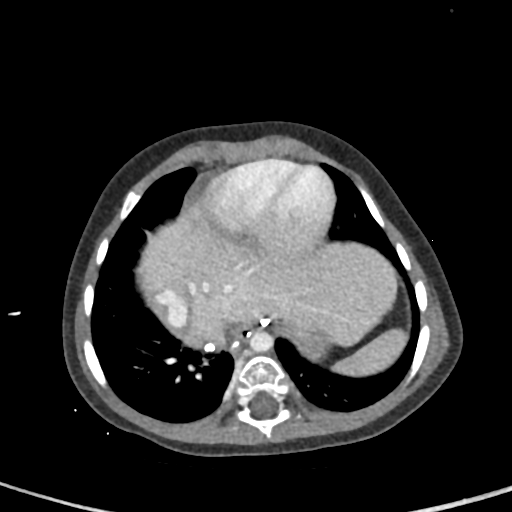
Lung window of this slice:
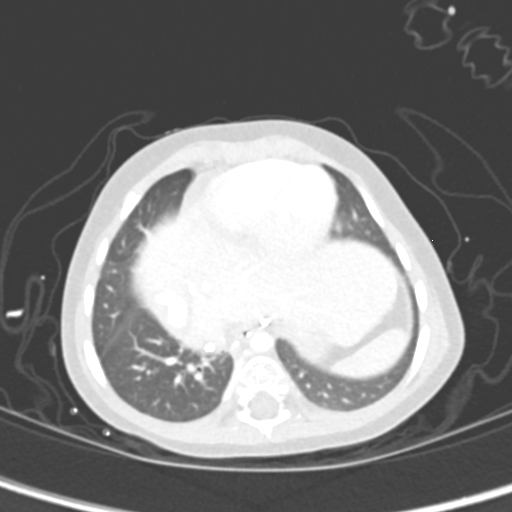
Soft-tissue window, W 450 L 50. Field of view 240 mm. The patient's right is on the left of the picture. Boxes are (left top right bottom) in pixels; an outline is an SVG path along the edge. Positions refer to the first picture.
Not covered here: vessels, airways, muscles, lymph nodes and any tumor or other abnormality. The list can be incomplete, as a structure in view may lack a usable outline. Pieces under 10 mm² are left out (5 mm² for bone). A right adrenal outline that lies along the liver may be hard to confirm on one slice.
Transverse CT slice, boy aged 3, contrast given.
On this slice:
Right lung: outline M183 168H190L195 176L176 213L150 229H142L145 238L137 249V258L131 268L132 286L141 304L179 342L180 350L188 348L199 355L200 368L209 365V355L226 353L233 360V369L221 400L212 411L190 421H165L135 409L110 385L94 347L92 308L100 270L121 225L157 180Z with a hole M189 363L202 372L200 381L187 370Z
Liver: outline M193 205L221 240L247 249L275 266H296L327 243L367 246L382 255L395 272L394 302L381 320L350 346L282 328L267 316L225 326L226 342L220 350L211 341L194 347L172 333L149 307L137 278L138 265L149 239Z
Heart: outline M259 159L317 166L333 185L335 204L327 229L313 249L296 263H274L247 247L227 241L207 223L200 210L198 197L211 179Z
Esophagus: (231 323 257 341)
Spinal canal: outline M263 393L269 395L274 399L277 404V409L275 413L270 417L258 418L255 417L251 412V402L255 396Z
Left lung: outline M322 164L341 170L353 181L369 212L394 247L413 288L419 311L415 351L402 381L384 398L351 412L331 411L309 402L290 379L274 351L276 339L285 337L309 358L332 359L335 371L363 376L390 365L407 340L406 331L397 321L401 282L391 264L370 247L330 238L335 195Z
Stomach: outline M291 332L306 334L326 342L330 345V351L328 355L319 362L313 361L308 358L298 349L289 336V333Z
Spleen: outline M398 328L405 331V342L397 357L388 366L373 373L360 376L339 373L331 369L332 366L384 333Z
Bones: (84 285 93 314); (84 341 104 384); (96 239 107 263); (121 192 139 218); outline M258 356L270 358L277 364L284 375L278 380L277 384L279 386L286 385L287 390L284 393H278L276 397L273 394V390L268 391L265 389H257L246 396L248 399L243 404L240 402L241 396L238 393V388L246 389L248 386L241 381L238 376L245 365L250 360Z; outline M245 408L249 410V416L257 421L272 420L278 416L281 409L287 410L289 416L283 421L275 424L271 428L268 437L257 427L242 421L238 417V413L243 411Z; outline M362 190L372 200L383 221V225H381L372 215L362 194Z; (396 244 410 269); (411 326 429 376); (415 281 426 310)
Skin surface: outline M263 121L294 122L323 130L351 145L375 166L425 236L443 270L461 323V348L453 368L437 390L404 419L373 437L345 445L279 455L225 458L187 455L113 425L98 414L77 389L66 364L62 337L68 274L100 195L116 172L133 156L155 142L185 130Z